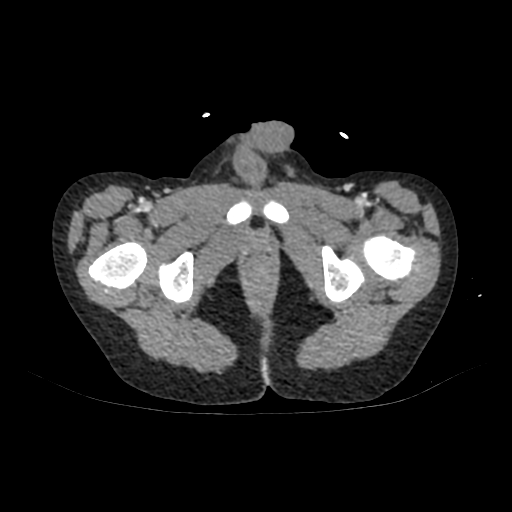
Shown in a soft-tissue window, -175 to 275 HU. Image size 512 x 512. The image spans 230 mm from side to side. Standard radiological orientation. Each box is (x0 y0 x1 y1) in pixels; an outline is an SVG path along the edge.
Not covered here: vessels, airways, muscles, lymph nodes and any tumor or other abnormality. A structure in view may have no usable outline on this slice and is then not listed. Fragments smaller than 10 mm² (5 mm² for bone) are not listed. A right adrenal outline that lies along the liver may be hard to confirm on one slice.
Transverse CT slice, male, 5 years old, with intravenous contrast.
Structures:
[{"structure": "rectum", "location": ["outline M252 256H265L271 262V284L266 296L262 299L255 298L250 293L246 283L244 274V264L245 261Z"]},
{"structure": "prostate", "location": ["(247 232 268 252)"]},
{"structure": "right proximal femur", "location": ["outline M127 243L138 244L146 256L142 270L128 285L124 287H113L93 278L90 275L89 269L98 258Z"]},
{"structure": "left proximal femur", "location": ["outline M377 236L385 237L402 246L410 248L413 251L409 269L405 275L398 278L386 277L376 271L370 264L364 254V246L367 240Z"]},
{"structure": "other bones", "location": ["outline M184 252L191 253L193 257V288L189 299L182 302H176L166 297L162 291L159 284L158 271L161 265L170 264Z", "(227 201 251 224)", "(263 201 288 223)", "outline M324 246L330 247L340 260H351L360 269L364 278L359 287L349 297L339 302L332 301L325 293L324 272L321 255V250Z"]},
{"structure": "outer skin contour", "location": ["outline M263 122L284 125L303 157L321 173L330 176L365 171L413 174L433 184L449 205L457 235V268L449 301L410 371L398 384L378 397L354 403H324L269 395L237 405L211 406L150 395L130 385L115 371L74 312L61 287L53 256V222L60 200L72 185L103 172L177 176L187 172L231 136Z"]}]